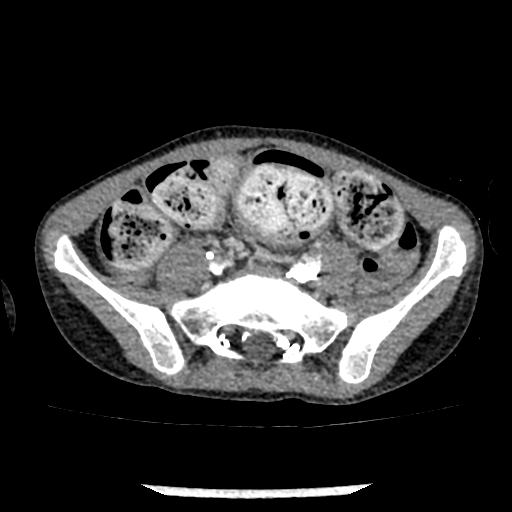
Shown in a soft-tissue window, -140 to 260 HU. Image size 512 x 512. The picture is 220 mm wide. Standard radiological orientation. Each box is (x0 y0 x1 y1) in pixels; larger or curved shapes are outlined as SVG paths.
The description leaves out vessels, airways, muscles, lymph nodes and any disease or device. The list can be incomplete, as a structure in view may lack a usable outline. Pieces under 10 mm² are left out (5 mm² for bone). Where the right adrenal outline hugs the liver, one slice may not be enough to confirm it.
CT, axial slice, 6-year-old male, IV contrast given.
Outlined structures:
[{"structure": "large bowel", "location": ["outline M272 147L307 156L330 173L351 168L373 174L385 182L398 198L419 237V256L410 273L377 293L362 294L358 290L360 260L364 256L377 258L378 254L350 239L334 215L308 241L286 245L269 243L251 235L241 227L227 206L226 217L215 231L179 228L175 239L160 257L142 269L150 274L148 285H135L116 275L126 270L117 269L108 262L97 239L102 212L116 197L136 185L150 170L167 162L220 153L245 155Z"]},
{"structure": "bone", "location": ["outline M63 235L67 237L81 262L105 286L126 299L153 306L163 314L183 358V365L178 371L168 374L155 367L137 329L92 287L75 276L60 271L55 266L54 252L57 249L58 240Z", "outline M248 274L289 282L326 308L344 312L347 325L321 351L305 352L300 360L285 362L282 360L303 349L305 340L297 331L277 328L270 332L237 323L221 325L215 333L219 343L240 356L230 358L219 355L208 345L195 342L172 315V308L177 302L198 298L221 283Z", "outline M445 226L452 227L465 245L466 260L461 273L441 280L408 310L379 343L369 373L363 380L357 383L343 380L339 374V363L356 326L367 317L395 306L424 278L436 254L439 233Z"]},
{"structure": "body surface (skin)", "location": ["outline M215 126L303 130L328 136L464 204L481 232L483 263L473 314L453 350L432 369L406 385L347 405L294 400L228 401L184 395L125 381L87 361L64 338L42 294L34 254L42 219L61 198L79 186L181 136Z"]}]